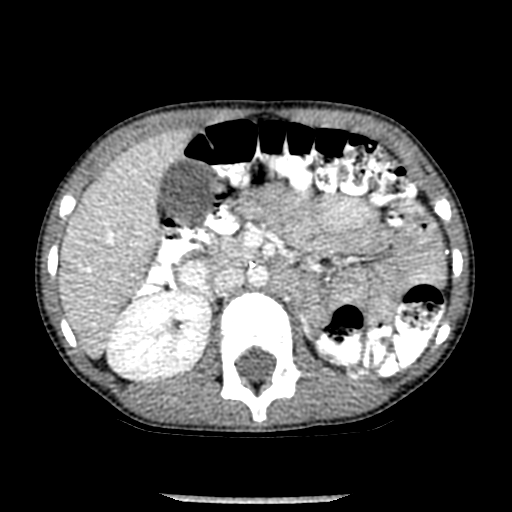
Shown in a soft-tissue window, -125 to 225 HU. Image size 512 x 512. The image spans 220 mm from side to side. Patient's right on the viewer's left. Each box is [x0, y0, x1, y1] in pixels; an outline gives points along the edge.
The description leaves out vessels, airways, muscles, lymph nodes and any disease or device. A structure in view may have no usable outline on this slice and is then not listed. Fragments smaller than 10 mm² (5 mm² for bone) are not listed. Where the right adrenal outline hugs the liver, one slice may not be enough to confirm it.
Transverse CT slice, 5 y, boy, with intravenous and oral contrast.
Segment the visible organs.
[{"structure": "liver", "location": ["outline 183,127 190,127 192,131 181,151 164,170 157,186 155,211 158,227 147,266 133,293 113,316 100,355 91,359 78,342 60,299 59,262 66,228 86,188 113,158 148,136"]},
{"structure": "right kidney", "location": ["outline 180,290 202,296 211,307 208,338 196,364 178,375 151,380 132,380 116,373 108,363 106,347 117,316 138,300"]},
{"structure": "large bowel", "location": ["outline 244,116 268,116 339,127 371,136 409,172 418,190 416,199 425,206 424,212 407,225 394,228 386,221 386,208 372,204 365,196 350,195 340,190 327,193 313,183 299,191 285,180 269,176 266,167 258,162 251,185 246,189 235,187 223,198 223,202 240,216 240,229 229,235 216,236 185,260 175,272 176,287 132,301 152,263 159,219 163,216 181,224 192,223 204,215 211,203 214,173 206,163 180,155 188,140 203,124", "outline 420,282 440,287 447,302 425,349 408,367 391,377 382,378 359,362 334,364 315,354 314,337 336,304 351,302 373,321 391,322 402,294"]},
{"structure": "gallbladder", "location": ["outline 182,159 203,164 212,174 211,196 205,211 198,218 185,223 172,217 158,203 158,193 164,174 172,163"]},
{"structure": "duodenum", "location": ["[177, 253, 215, 299]"]},
{"structure": "pancreas", "location": ["[215, 238, 257, 268]"]},
{"structure": "small bowel", "location": ["outline 267,182 283,184 299,193 319,192 325,196 341,193 364,199 384,211 383,220 392,231 405,229 426,215 432,216 441,229 447,254 444,285 429,279 413,281 398,296 388,319 374,319 356,301 335,301 325,312 310,341 289,307 271,286 268,261 274,255 282,255 286,251 285,244 276,235 245,221 234,202 239,194"]},
{"structure": "vertebral canal", "location": ["[237, 347, 274, 380]"]},
{"structure": "bone", "location": ["[48, 246, 57, 275]", "[59, 195, 75, 216]", "[61, 320, 76, 346]", "outline 252,294 271,298 286,313 291,334 292,361 298,372 293,394 288,398 273,399 266,407 265,418 261,421 253,418 252,411 241,400 226,399 221,395 224,386 222,315 233,299 with a hole 252,344 268,350 277,359 272,384 257,398 240,383 233,365 233,361", "[435, 198, 451, 219]", "[436, 324, 449, 343]", "[452, 250, 462, 275]"]},
{"structure": "body surface (skin)", "location": ["outline 202,100 319,100 367,108 395,120 410,131 444,172 458,197 471,235 475,266 472,304 463,332 444,363 429,379 393,406 354,423 292,431 222,433 166,429 140,423 118,411 84,384 59,355 42,321 34,283 36,243 44,214 59,182 79,155 115,124 159,106"]}]